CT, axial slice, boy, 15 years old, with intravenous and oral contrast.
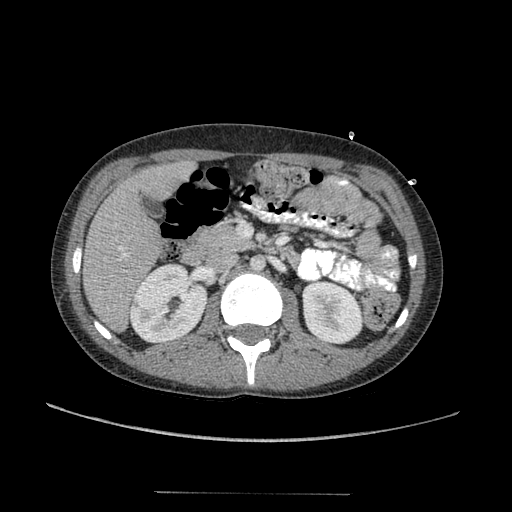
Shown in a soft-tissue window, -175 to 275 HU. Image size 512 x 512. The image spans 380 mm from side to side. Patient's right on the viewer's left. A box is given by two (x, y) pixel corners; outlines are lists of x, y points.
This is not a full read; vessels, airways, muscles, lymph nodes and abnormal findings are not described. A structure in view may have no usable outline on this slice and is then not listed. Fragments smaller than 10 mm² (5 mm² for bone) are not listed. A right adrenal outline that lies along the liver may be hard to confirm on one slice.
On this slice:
Vertebral canal: outline (243, 323) (257, 324) (263, 327) (266, 330) (266, 332) (257, 342) (253, 344) (245, 344) (234, 334) (233, 331) (235, 327)
Liver: outline (192, 160) (197, 165) (194, 171) (167, 198) (156, 199) (140, 189) (136, 192) (139, 210) (158, 225) (160, 245) (155, 260) (131, 294) (125, 329) (114, 331) (94, 313) (84, 291) (83, 258) (90, 224) (105, 198) (132, 174) (153, 165)
Gallbladder: outline (138, 192) (150, 197) (160, 204) (163, 213) (162, 218) (150, 216) (141, 210) (137, 195)
Pancreas: outline (220, 225) (231, 225) (239, 236) (247, 240) (254, 241) (255, 247) (246, 249) (225, 249) (209, 245) (198, 239) (200, 234) (206, 228) (215, 228)
Duodenum: outline (196, 243) (201, 244) (206, 250) (203, 259) (199, 263) (194, 265) (184, 262) (181, 259) (181, 256) (185, 249) (188, 246); outline (260, 246) (286, 246) (293, 249) (300, 256) (297, 267) (294, 267) (284, 256) (267, 252) (263, 250)
Small bowel: outline (311, 168) (349, 180) (360, 189) (365, 200) (380, 208) (382, 221) (379, 227) (383, 244) (393, 244) (400, 253) (401, 274) (394, 291) (380, 285) (369, 285) (358, 291) (329, 277) (302, 279) (297, 275) (302, 250) (318, 248) (355, 255) (356, 238) (353, 235) (333, 235) (313, 227) (263, 223) (234, 202) (236, 187) (247, 180) (261, 198) (282, 200) (309, 184)
Large bowel: outline (214, 165) (225, 167) (232, 177) (230, 201) (225, 215) (190, 236) (183, 244) (177, 258) (161, 263) (159, 256) (163, 238) (160, 222) (166, 214) (166, 202) (198, 170); outline (261, 159) (270, 159) (291, 166) (306, 167) (307, 184) (305, 186) (296, 187) (283, 197) (271, 198) (262, 196) (256, 188) (256, 183) (249, 176) (249, 169); outline (373, 286) (381, 288) (389, 294) (397, 293) (400, 297) (394, 314) (385, 326) (379, 331) (375, 331) (367, 327) (363, 319) (362, 294) (367, 289)
Right kidney: outline (172, 263) (184, 267) (190, 287) (204, 287) (205, 306) (197, 323) (189, 332) (169, 341) (151, 342) (142, 338) (132, 325) (132, 299) (148, 274) (160, 266)
Left kidney: outline (315, 282) (328, 282) (338, 285) (348, 291) (354, 298) (361, 313) (361, 327) (351, 340) (345, 343) (327, 342) (316, 337) (308, 329) (303, 315) (303, 292) (306, 286)
Bone: (72, 248)-(81, 272); (94, 322)-(111, 338); outline (243, 273) (264, 277) (279, 292) (282, 304) (281, 314) (271, 324) (264, 326) (242, 323) (231, 326) (224, 320) (221, 310) (222, 295) (226, 287); outline (230, 336) (246, 345) (255, 345) (259, 341) (264, 339) (268, 339) (270, 341) (269, 348) (266, 351) (260, 352) (256, 359) (254, 366) (254, 378) (253, 383) (251, 384) (248, 382) (246, 364) (242, 355) (229, 344) (227, 339); (396, 309)-(407, 327); (409, 255)-(416, 267)
Body surface (skin): outline (200, 124) (255, 124) (351, 138) (386, 158) (412, 183) (433, 222) (441, 251) (443, 276) (439, 301) (429, 325) (396, 366) (365, 385) (322, 397) (230, 396) (205, 399) (126, 381) (101, 367) (79, 345) (60, 315) (51, 279) (54, 238) (70, 195) (87, 171) (118, 146) (149, 134)